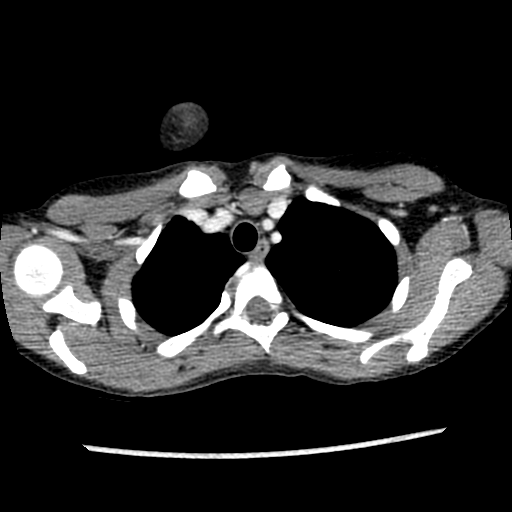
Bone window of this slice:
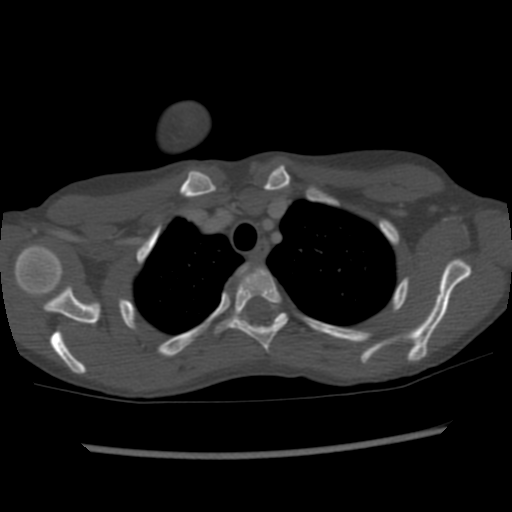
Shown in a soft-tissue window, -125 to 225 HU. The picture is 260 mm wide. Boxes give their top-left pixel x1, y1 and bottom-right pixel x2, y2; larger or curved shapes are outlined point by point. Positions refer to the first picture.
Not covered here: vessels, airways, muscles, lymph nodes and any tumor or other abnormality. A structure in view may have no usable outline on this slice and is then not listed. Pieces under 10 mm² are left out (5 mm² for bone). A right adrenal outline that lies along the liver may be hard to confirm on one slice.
Transverse CT slice, girl aged 10, with intravenous and oral contrast.
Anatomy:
| Organ or tissue | Where |
|---|---|
| Vertebral canal | x1=247 y1=297 x2=270 y2=321 |
| Right lung | outline [177, 216, 191, 222, 203, 234, 225, 235, 243, 257, 243, 262, 227, 278, 217, 306, 205, 319, 172, 335, 161, 331, 142, 316, 134, 301, 133, 284, 161, 234] |
| Left lung | outline [300, 198, 355, 214, 373, 224, 385, 237, 395, 255, 396, 279, 391, 297, 378, 312, 352, 325, 327, 323, 302, 312, 272, 274, 266, 258, 282, 240, 278, 226, 280, 220, 288, 207] |
| Esophagus | x1=248 y1=238 x2=269 y2=261 |
| Bone | x1=14 y1=245 x2=61 y2=295; outline [68, 286, 71, 287, 73, 294, 82, 303, 89, 304, 96, 302, 99, 305, 99, 318, 95, 323, 79, 322, 61, 313, 46, 311, 44, 309, 44, 305, 49, 300, 54, 298]; outline [55, 331, 59, 331, 61, 333, 63, 341, 71, 354, 84, 365, 85, 371, 83, 373, 77, 373, 71, 370, 53, 350, 50, 345, 50, 336]; x1=119 y1=299 x2=134 y2=328; x1=136 y1=227 x2=160 y2=262; outline [224, 292, 229, 297, 229, 306, 224, 311, 214, 317, 209, 322, 208, 325, 193, 338, 189, 344, 182, 350, 171, 356, 166, 356, 158, 350, 163, 342, 185, 332, 188, 332, 205, 322, 220, 304, 222, 294]; x1=180 y1=170 x2=215 y2=197; outline [260, 267, 264, 268, 271, 276, 279, 294, 280, 301, 273, 306, 260, 295, 254, 295, 246, 302, 238, 316, 241, 319, 245, 319, 250, 325, 267, 327, 279, 313, 284, 312, 287, 315, 287, 322, 275, 333, 267, 349, 254, 337, 239, 329, 228, 327, 215, 332, 216, 327, 221, 322, 234, 314, 236, 291, 239, 283, 244, 276]; x1=264 y1=164 x2=289 y2=190; outline [304, 317, 339, 328, 366, 332, 368, 336, 362, 341, 357, 342, 333, 337, 311, 327, 303, 319]; x1=306 y1=188 x2=338 y2=205; outline [456, 259, 465, 262, 471, 268, 471, 273, 454, 287, 449, 298, 447, 310, 427, 342, 426, 354, 420, 359, 414, 361, 409, 360, 407, 355, 414, 343, 411, 339, 400, 337, 383, 345, 364, 363, 362, 362, 360, 356, 367, 348, 395, 336, 406, 334, 425, 320, 434, 306, 444, 268, 449, 262]; x1=378 y1=220 x2=399 y2=243; x1=393 y1=278 x2=408 y2=309 |
| Body surface (skin) | outline [182, 103, 198, 106, 207, 117, 206, 131, 195, 148, 195, 153, 202, 158, 238, 160, 269, 152, 330, 155, 390, 150, 428, 159, 466, 190, 498, 202, 510, 213, 510, 299, 488, 326, 445, 361, 412, 375, 375, 383, 340, 386, 301, 377, 253, 375, 173, 395, 125, 397, 74, 385, 51, 375, 21, 352, 1, 302, 1, 219, 36, 206, 76, 182, 149, 170, 161, 165, 168, 156, 158, 137, 160, 121, 169, 109] |